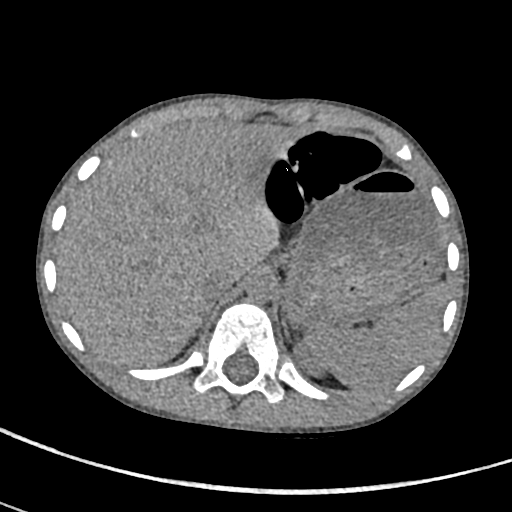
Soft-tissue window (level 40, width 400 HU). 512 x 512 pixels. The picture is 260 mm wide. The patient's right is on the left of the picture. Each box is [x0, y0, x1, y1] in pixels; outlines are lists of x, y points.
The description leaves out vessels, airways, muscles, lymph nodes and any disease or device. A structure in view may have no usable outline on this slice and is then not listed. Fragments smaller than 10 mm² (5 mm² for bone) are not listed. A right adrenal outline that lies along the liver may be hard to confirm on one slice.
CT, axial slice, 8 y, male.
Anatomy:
| Structure | Location |
|---|---|
| Liver | outline 214,117 302,128 270,158 260,180 261,201 277,228 277,239 257,264 209,302 188,341 172,359 144,368 107,363 82,342 60,297 58,252 71,204 101,164 122,145 172,124 |
| Right adrenal gland | outline 215,301 212,311 198,337 198,333 204,322 206,315 211,305 |
| Spinal canal | [224, 353, 257, 383] |
| Large intestine | outline 311,129 364,136 382,149 384,162 330,193 314,205 293,229 287,230 278,224 266,206 262,194 264,177 280,151 299,134 |
| Left adrenal gland | [280, 298, 291, 345] |
| Stomach | outline 384,169 394,169 415,179 429,198 441,228 445,249 444,272 401,304 364,323 348,327 302,324 288,305 285,277 305,219 350,183 |
| Left kidney | outline 297,340 301,340 309,349 311,355 326,369 327,372 324,375 311,376 308,375 301,368 298,363 294,347 294,343 |
| Spleen | outline 440,281 445,284 445,296 437,339 421,360 391,384 368,390 348,387 315,356 306,341 305,334 313,330 369,328 |
| Skeleton | [44, 260, 56, 290]; [52, 206, 65, 230]; [62, 322, 83, 349]; [78, 157, 99, 179]; outline 194,352 198,352 202,356 202,363 200,365 192,365 165,377 146,380 136,377 130,373 131,370 160,369 178,366 183,364; outline 240,304 257,307 269,320 277,350 275,367 281,369 286,362 291,363 306,382 326,394 325,398 310,397 284,380 280,382 283,391 281,399 274,402 256,389 246,393 233,393 221,385 213,385 202,392 196,389 195,382 208,364 208,350 218,322 226,310 with a hole 236,349 248,350 259,364 256,377 242,386 230,382 221,370 225,358; [397, 145, 410, 159]; [397, 365, 424, 390]; [431, 187, 449, 216]; [443, 301, 456, 330]; [447, 243, 458, 269] |
| Outer skin contour | outline 201,93 273,99 314,98 365,108 391,120 410,134 449,186 459,208 467,241 469,282 463,321 453,348 437,374 415,396 383,419 355,429 302,437 198,426 165,419 133,409 103,391 69,359 53,337 38,297 36,250 44,209 55,187 83,152 128,116 163,100 |